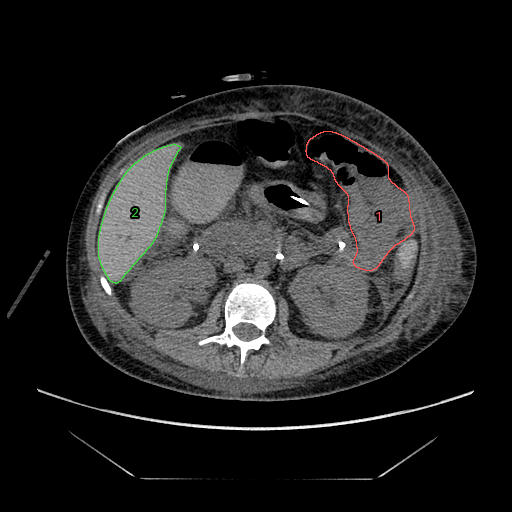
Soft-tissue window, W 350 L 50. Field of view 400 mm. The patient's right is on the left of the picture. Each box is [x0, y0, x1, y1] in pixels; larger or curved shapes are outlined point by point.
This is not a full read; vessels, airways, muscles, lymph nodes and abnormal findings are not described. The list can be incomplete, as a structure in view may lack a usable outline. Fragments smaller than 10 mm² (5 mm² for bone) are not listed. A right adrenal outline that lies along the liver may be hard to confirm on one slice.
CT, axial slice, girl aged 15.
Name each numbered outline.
1: small intestine
2: liver
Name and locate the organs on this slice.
Spinal canal: [234, 323, 258, 340]
Liver: outline 171,144 181,147 168,171 165,211 157,235 121,280 112,282 98,257 98,236 108,202 123,175 135,162 153,150
Stomach: [250, 179, 326, 221]
Duodenum: outline 216,222 258,224 307,240 319,238 343,226 351,237 353,255 346,262 333,261 318,255 296,267 280,269 268,261 247,259 231,253 211,256 193,253 190,249 191,241 200,231
Small intestine: outline 323,131 341,134 383,159 388,165 390,180 408,196 414,230 372,270 356,267 352,262 357,248 348,222 347,194 329,169 306,155 308,140
Large intestine: outline 206,139 220,139 233,145 245,160 245,174 214,219 205,223 193,222 184,239 177,243 166,243 162,239 162,229 168,217 172,181 190,151; outline 271,117 287,118 297,127 304,138 302,143 293,148 289,164 282,168 270,168 264,165 241,144 234,133 236,123 241,120; [391, 238, 418, 285]
Right kidney: outline 188,257 209,260 215,268 218,283 209,289 208,301 202,305 193,303 189,318 177,328 157,327 134,316 129,307 129,297 138,275 156,264
Left kidney: outline 328,262 349,266 362,274 367,283 367,305 363,323 355,333 342,338 323,337 309,329 298,306 288,293 290,283 302,268
Bones: [102, 279, 110, 292]; outline 240,284 256,284 264,288 271,296 275,308 273,319 264,329 248,321 240,321 232,327 234,335 242,341 251,341 260,336 267,340 266,343 263,343 257,349 249,349 243,360 240,348 235,344 229,346 216,341 201,343 207,338 220,336 224,332 226,327 226,302 234,288
Skin surface: outline 243,79 321,88 374,107 420,144 444,175 465,211 475,245 475,276 463,309 434,342 394,371 374,381 308,399 238,401 188,395 152,385 114,367 92,349 76,323 66,282 66,249 74,210 94,170 132,131 182,102 214,94